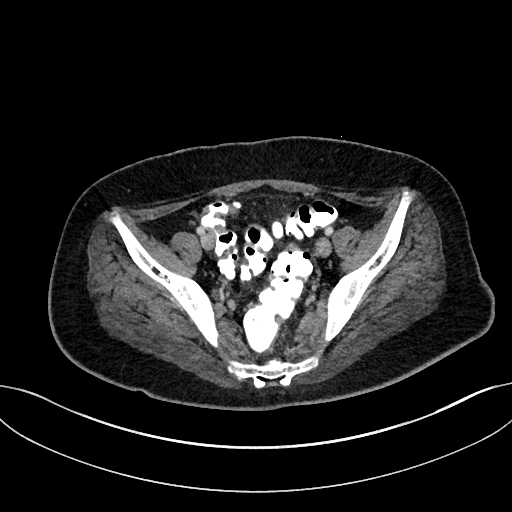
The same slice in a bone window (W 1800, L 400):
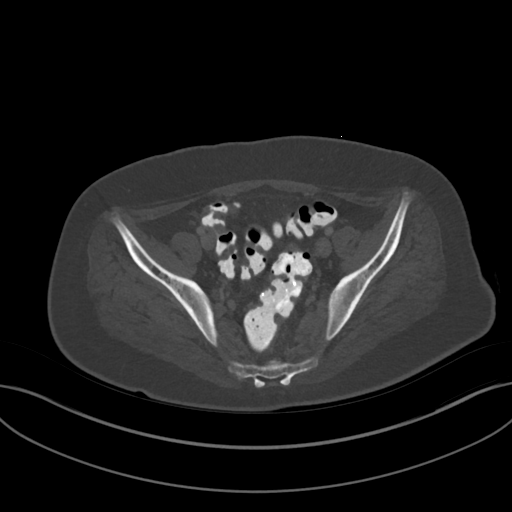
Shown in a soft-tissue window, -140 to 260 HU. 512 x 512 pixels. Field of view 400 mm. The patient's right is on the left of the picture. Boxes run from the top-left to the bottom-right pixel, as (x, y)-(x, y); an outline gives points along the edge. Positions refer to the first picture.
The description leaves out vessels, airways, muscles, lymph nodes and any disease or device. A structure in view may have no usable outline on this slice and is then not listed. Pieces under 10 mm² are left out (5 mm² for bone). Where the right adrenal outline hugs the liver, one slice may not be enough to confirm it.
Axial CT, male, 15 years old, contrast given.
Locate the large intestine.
Outline (314, 199) (333, 205) (337, 209) (337, 217) (311, 237) (296, 241) (310, 251) (313, 270) (273, 344) (266, 352) (257, 354) (248, 344) (242, 320) (267, 285) (268, 270) (274, 259) (270, 257) (265, 269) (249, 282) (225, 278) (216, 263) (216, 235) (201, 224) (200, 212) (215, 200) (240, 202) (241, 210) (228, 215) (225, 222) (235, 231) (237, 244) (242, 246) (243, 231) (248, 224) (265, 227) (301, 202); 59.9 cm².
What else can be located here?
Bones: outline (117, 216) (147, 253) (161, 266) (175, 274) (193, 280) (201, 288) (207, 296) (213, 312) (217, 345) (213, 345) (206, 339) (171, 292) (143, 271) (132, 259) (113, 221) (113, 218); outline (310, 358) (314, 358) (317, 360) (316, 365) (305, 371) (295, 374) (290, 379) (287, 385) (280, 383) (280, 380) (285, 377) (285, 374) (281, 374) (271, 378) (257, 375) (256, 377) (264, 382) (261, 387) (257, 387) (254, 384) (254, 379) (252, 377) (239, 377) (228, 368) (229, 364) (232, 362) (237, 362) (244, 365) (253, 364) (256, 366) (265, 366) (272, 360) (280, 363) (298, 364); outline (405, 192) (407, 192) (409, 202) (395, 251) (368, 284) (348, 320) (331, 339) (327, 340) (325, 338) (328, 322) (327, 306) (331, 292) (344, 276) (361, 267) (377, 251)
Skin surface: outline (288, 136) (333, 138) (401, 152) (422, 160) (441, 173) (459, 198) (479, 269) (493, 294) (495, 310) (489, 328) (429, 367) (382, 389) (339, 401) (269, 411) (221, 411) (167, 403) (113, 385) (73, 363) (52, 334) (48, 317) (48, 287) (64, 225) (84, 191) (104, 176) (153, 156) (196, 146)